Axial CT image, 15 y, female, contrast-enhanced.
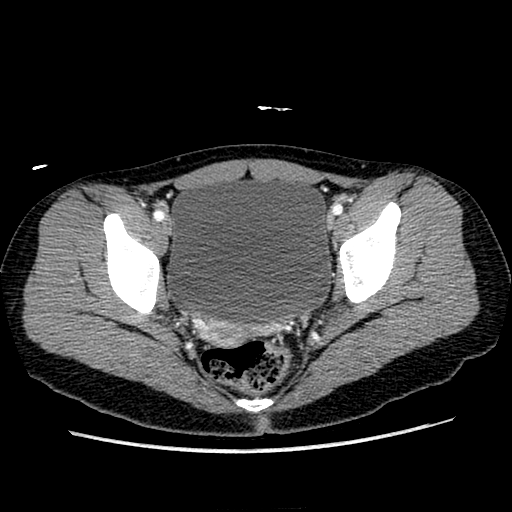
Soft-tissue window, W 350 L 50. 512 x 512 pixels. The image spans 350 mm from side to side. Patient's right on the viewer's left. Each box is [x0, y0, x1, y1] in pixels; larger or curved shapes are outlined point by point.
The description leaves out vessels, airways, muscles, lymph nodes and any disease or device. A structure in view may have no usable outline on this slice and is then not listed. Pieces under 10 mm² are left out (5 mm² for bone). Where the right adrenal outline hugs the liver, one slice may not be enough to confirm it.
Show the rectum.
Outline 251,339 262,339 280,344 288,349 291,356 287,373 269,391 259,395 241,393 213,380 201,368 199,356 203,349 212,346 232,346; area 18.1 cm².
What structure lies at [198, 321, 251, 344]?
Uterus with cervix.
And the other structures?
Bladder: outline 240,180 297,182 313,188 323,198 331,277 325,298 315,307 285,319 242,322 193,315 172,301 167,276 173,245 172,210 176,198 195,186; area 96.9 cm²
Bone: outline 112,213 120,217 127,233 151,250 158,260 156,300 147,313 141,313 128,305 117,295 110,283 103,223; [236, 398, 272, 411]; outline 390,202 397,205 401,214 395,232 395,252 390,273 375,293 363,301 353,302 345,292 339,250 346,240 373,224
Body surface (skin): outline 230,144 283,144 362,160 410,164 429,170 464,189 482,210 510,265 510,296 491,348 467,362 447,382 391,403 361,419 288,437 270,436 254,441 182,439 152,433 58,395 36,380 20,354 1,296 1,257 25,215 41,199 78,178